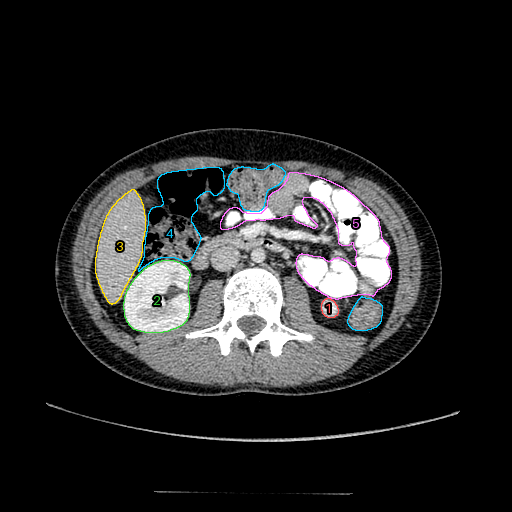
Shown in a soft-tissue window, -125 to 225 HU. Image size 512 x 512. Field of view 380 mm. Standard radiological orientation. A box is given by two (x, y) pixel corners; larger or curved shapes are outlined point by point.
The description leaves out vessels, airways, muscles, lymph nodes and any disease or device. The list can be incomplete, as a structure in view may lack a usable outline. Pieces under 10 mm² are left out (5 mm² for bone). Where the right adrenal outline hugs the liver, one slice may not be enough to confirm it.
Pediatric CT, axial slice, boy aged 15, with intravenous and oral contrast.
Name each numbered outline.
1: left kidney
2: right kidney
3: liver
4: large bowel
5: small bowel
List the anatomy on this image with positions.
- Liver: outline (131, 189) (134, 189) (140, 197) (144, 209) (145, 231) (142, 252) (121, 296) (111, 304) (104, 296) (95, 273) (97, 245) (109, 210)
- Right kidney: outline (161, 260) (180, 262) (189, 270) (187, 320) (182, 325) (163, 332) (133, 329) (124, 316) (123, 302) (126, 290) (144, 268)
- Large bowel: outline (203, 167) (221, 168) (224, 188) (217, 195) (206, 191) (196, 199) (197, 210) (191, 221) (201, 238) (193, 256) (188, 261) (161, 257) (138, 271) (144, 256) (148, 213) (152, 207) (163, 203) (157, 188) (158, 177) (166, 172); (226, 163)-(285, 211); (347, 296)-(382, 330)
- Duodenum: outline (221, 236) (237, 236) (245, 240) (266, 238) (284, 246) (290, 251) (273, 252) (258, 246) (250, 250) (245, 250) (233, 245) (222, 244) (214, 248) (209, 253) (209, 263) (207, 267) (203, 269) (195, 269) (193, 267) (194, 258) (201, 246) (205, 242)
- Small bowel: outline (289, 172) (318, 176) (343, 187) (378, 219) (381, 236) (389, 246) (386, 261) (391, 278) (373, 296) (358, 294) (331, 298) (309, 285) (298, 273) (295, 262) (301, 253) (320, 256) (328, 261) (339, 257) (354, 266) (356, 264) (353, 243) (338, 243) (338, 229) (331, 213) (315, 198) (304, 197) (302, 200) (308, 215) (317, 224) (315, 228) (295, 221) (292, 215) (246, 220) (232, 228) (220, 228) (222, 216) (229, 208) (260, 213) (267, 205) (268, 196) (285, 182)
- Pancreas: (222, 228)-(237, 233)
- Left kidney: (321, 298)-(338, 317)
- Bone: outline (251, 268) (265, 270) (278, 281) (282, 293) (280, 322) (292, 330) (309, 334) (312, 338) (289, 339) (283, 344) (281, 353) (277, 356) (272, 355) (268, 340) (258, 342) (252, 352) (247, 341) (258, 334) (267, 323) (256, 313) (243, 315) (236, 320) (236, 325) (245, 336) (243, 339) (234, 337) (226, 355) (221, 352) (219, 342) (214, 337) (187, 338) (186, 334) (210, 328) (221, 321) (224, 314) (224, 290) (230, 278) (242, 270)
- Body surface (skin): outline (216, 128) (284, 132) (333, 144) (378, 166) (417, 204) (437, 243) (441, 288) (435, 314) (427, 330) (398, 363) (352, 387) (315, 395) (238, 393) (192, 397) (167, 393) (127, 379) (100, 362) (80, 341) (64, 314) (56, 288) (58, 241) (73, 205) (95, 178) (121, 158) (172, 136)